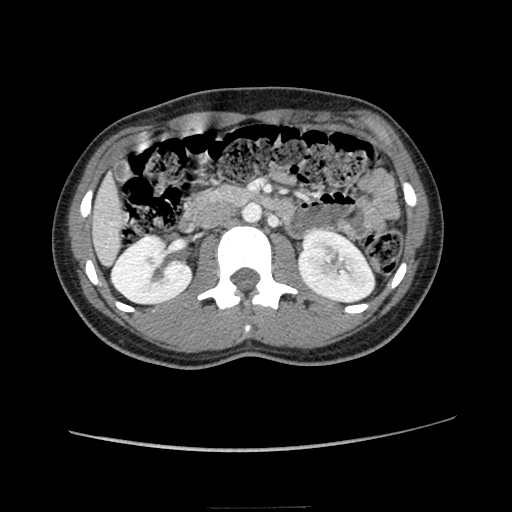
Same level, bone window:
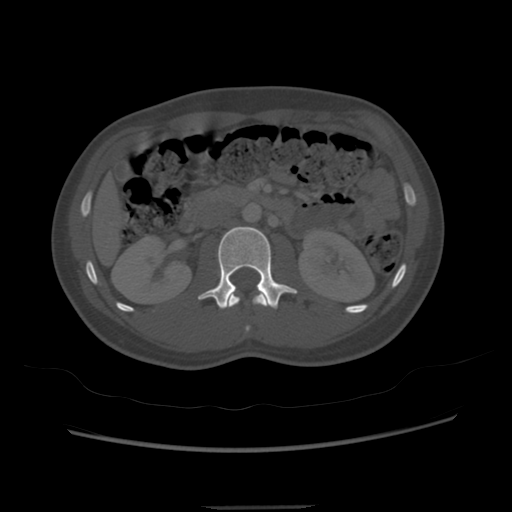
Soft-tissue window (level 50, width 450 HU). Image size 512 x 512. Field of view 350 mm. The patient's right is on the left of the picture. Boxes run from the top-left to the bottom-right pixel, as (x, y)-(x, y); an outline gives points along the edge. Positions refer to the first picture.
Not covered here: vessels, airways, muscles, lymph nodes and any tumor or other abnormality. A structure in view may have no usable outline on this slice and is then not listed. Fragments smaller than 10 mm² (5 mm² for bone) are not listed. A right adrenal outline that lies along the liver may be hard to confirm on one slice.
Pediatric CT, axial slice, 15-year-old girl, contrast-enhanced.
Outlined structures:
Liver at (92, 171)-(120, 267). Right kidney: outline (150, 235) (159, 237) (165, 243) (165, 248) (160, 253) (148, 259) (153, 266) (151, 280) (153, 282) (160, 279) (164, 275) (165, 265) (172, 261) (185, 263) (191, 270) (191, 277) (186, 287) (169, 299) (156, 303) (137, 303) (125, 297) (115, 287) (111, 272) (117, 259) (129, 247); (166, 233)-(178, 240). Gallbladder at (113, 160)-(130, 180). Large intestine at outline (254, 122) (347, 132) (373, 143) (380, 152) (380, 161) (374, 169) (342, 186) (328, 182) (303, 184) (282, 170) (247, 181) (225, 181) (209, 165) (194, 186) (190, 200) (173, 228) (143, 235) (126, 246) (121, 244) (119, 187) (132, 174) (129, 153) (167, 136) (208, 128) (225, 130); (362, 228)-(402, 275). Duodenum at outline (208, 191) (215, 192) (222, 198) (208, 202) (198, 211) (194, 227) (191, 231) (181, 231) (178, 228) (178, 225) (192, 201) (199, 194); outline (255, 195) (266, 197) (290, 198) (293, 201) (292, 211) (287, 218) (283, 219) (272, 209) (253, 200) (252, 197). Pancreas at outline (224, 185) (234, 186) (248, 190) (252, 193) (252, 195) (245, 204) (239, 206) (216, 191) (216, 188). The spinal canal is at (232, 268)-(259, 288). The small intestine is at (271, 172)-(295, 185); outline (380, 168) (384, 168) (393, 176) (400, 210) (398, 217) (385, 221) (385, 229) (369, 231) (361, 238) (323, 228) (312, 229) (299, 238) (288, 234) (285, 224) (300, 203) (333, 191) (354, 197) (362, 196) (366, 192) (357, 185) (358, 181) (364, 175). Left kidney at outline (314, 230) (337, 233) (360, 251) (374, 277) (374, 285) (369, 294) (356, 301) (344, 302) (320, 296) (308, 287) (300, 274) (298, 258) (304, 249) (304, 237). Bones at (80, 191)-(91, 216); (85, 260)-(98, 284); (115, 302)-(133, 311); outline (236, 226) (254, 227) (267, 238) (271, 251) (272, 278) (278, 283) (297, 290) (296, 293) (282, 293) (276, 308) (252, 302) (254, 296) (259, 293) (256, 285) (260, 276) (253, 268) (245, 266) (237, 269) (229, 277) (236, 287) (234, 294) (240, 298) (236, 304) (222, 309) (213, 297) (203, 299) (197, 297) (218, 284) (220, 279) (217, 249) (222, 236); (345, 304)-(367, 314); (391, 263)-(406, 287); (404, 183)-(416, 205). The skin surface is at outline (246, 86) (308, 88) (359, 98) (383, 110) (406, 132) (433, 176) (441, 203) (443, 244) (433, 281) (416, 311) (393, 338) (374, 351) (347, 361) (327, 365) (293, 365) (262, 357) (241, 357) (210, 367) (179, 369) (126, 355) (104, 342) (84, 322) (58, 278) (52, 253) (52, 226) (62, 188) (88, 145) (117, 120) (194, 92).